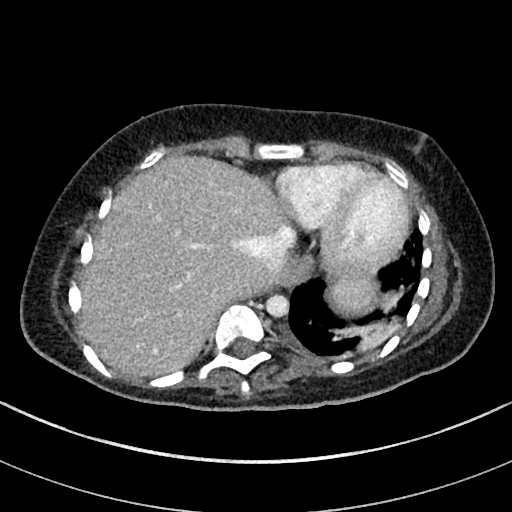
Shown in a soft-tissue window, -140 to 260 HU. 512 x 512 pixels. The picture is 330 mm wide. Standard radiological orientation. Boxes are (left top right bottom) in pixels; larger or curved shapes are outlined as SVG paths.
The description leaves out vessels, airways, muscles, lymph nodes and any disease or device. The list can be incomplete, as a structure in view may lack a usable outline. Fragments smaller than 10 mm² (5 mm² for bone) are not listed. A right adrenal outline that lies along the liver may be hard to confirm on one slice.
Pediatric CT, axial slice, male aged 13, contrast given.
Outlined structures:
- Vertebral canal: outline M238 338H247L253 344L251 351L247 355L242 357L235 355L231 349L232 343Z
- Left lung: outline M311 280H319L323 283V300L328 308L343 321L341 326L332 330L333 338L335 340H355L352 348L338 354L319 355L303 345L291 330L288 320L292 292L301 284Z; (362 316 370 321); outline M414 232L419 233L422 246L416 288L412 290L403 285H400L395 288L385 289L382 286L381 281L382 271L388 265L399 259L405 252V245Z
- Heart: outline M322 161L373 166L386 174L407 199L411 218L402 245L393 256L369 273L343 276L328 271L308 236L291 219L276 195L274 181L283 167Z
- Liver: outline M183 156L227 164L269 188L285 214V222L271 233L240 237L236 244L240 250L259 256L270 269L279 273L269 288L227 301L219 309L201 347L186 364L160 375H132L107 363L89 342L82 322L83 278L98 229L122 190L150 166Z
- Spleen: outline M345 279H362L370 282L374 287V293L369 302L356 309L346 310L337 307L332 301V292L337 284Z
- Stomach: outline M305 255L311 256L315 263L313 270L310 274L300 281L288 285L283 284L280 281V276L283 270L291 262Z
- Bone: outline M74 286L79 290L81 299L80 306L75 312L71 308L69 301L70 289Z; (81 237 92 263); outline M84 346H89L93 350L99 361L106 371L109 373L108 376L98 370L87 359L84 354Z; (99 199 110 217); (141 152 161 167); outline M177 371H180L182 373V378L178 382L167 386H155L151 384L153 380L172 374Z; outline M220 352L239 360H244L260 352H265L270 356L267 359L260 361L247 373H242L226 365H220L210 369L206 375L201 378L200 373L202 368L211 362Z; outline M235 305L245 306L254 313L259 320L263 335L256 341L248 337H235L230 340L224 347L219 349L216 342V331L220 323V318L232 306Z; (242 382 248 391); outline M273 145L297 146L302 150V152L300 155L295 157H263L259 149L262 146Z; (332 362 353 373); (380 336 399 356); (386 164 407 187); (407 304 419 325); (418 278 429 297); (419 212 429 233); (422 249 431 266)
- Body surface (skin): outline M199 103L347 112L398 123L430 136L451 159L467 185L485 224L493 252L495 288L491 311L465 353L440 371L363 401L317 409L237 413L197 411L125 399L67 373L38 354L21 328L20 298L34 245L58 196L90 156L127 125L165 108Z